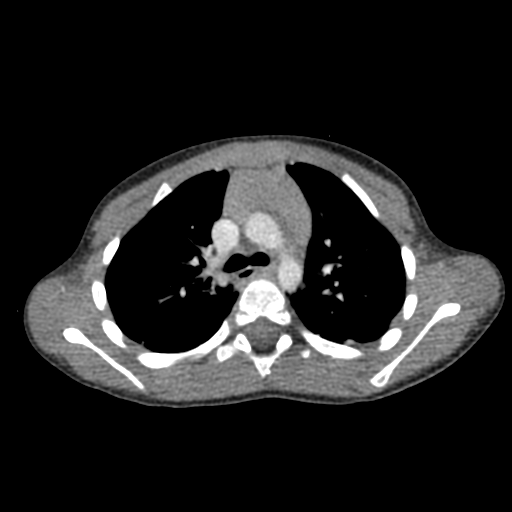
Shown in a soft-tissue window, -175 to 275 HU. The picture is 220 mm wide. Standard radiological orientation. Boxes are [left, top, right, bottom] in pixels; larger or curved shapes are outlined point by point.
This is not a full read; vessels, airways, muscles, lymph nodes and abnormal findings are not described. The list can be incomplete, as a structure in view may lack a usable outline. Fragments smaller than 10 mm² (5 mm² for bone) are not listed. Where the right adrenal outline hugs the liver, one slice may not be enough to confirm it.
Transverse CT slice, male aged 2, with intravenous and oral contrast.
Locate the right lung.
Outline 209,171 225,171 227,174 221,213 211,225 211,241 200,245 199,252 189,263 194,267 204,264 198,277 204,281 209,279 208,293 213,295 217,288 230,287 236,293 235,301 217,330 205,341 184,351 155,351 130,338 116,322 106,293 106,273 122,239 132,228 183,182.
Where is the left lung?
Outline 299,163 314,166 337,178 390,234 399,249 405,279 403,301 385,330 374,339 328,339 307,327 292,304 292,296 306,287 306,258 313,233 312,209 288,170 288,167 with a hole 325,261 338,261 342,266 321,279 314,272 with a hole 325,287 341,291 344,300 323,296 321,290.
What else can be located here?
- Thymus: outline 265,167 274,167 285,172 296,184 307,204 311,228 303,248 290,241 277,219 269,212 253,210 241,222 229,219 223,213 231,174 242,168
- Esophagus: [234, 265, 276, 283]
- Spinal canal: [249, 320, 277, 349]
- Skeleton: outline 70,327 74,327 79,330 96,347 129,371 141,383 143,387 138,387 126,375 115,368 90,347 83,344 72,343 68,341 65,338 63,332 66,328; [92, 281, 105, 309]; [102, 319, 125, 347]; [103, 237, 119, 264]; outline 225,321 227,322 229,330 227,335 218,345 206,353 187,355 177,359 166,367 160,368 149,367 143,364 138,358 141,354 147,352 161,354 182,354 189,352 208,341 221,328; [153, 183, 170, 204]; [217, 334, 250, 361]; [236, 279, 289, 324]; outline 285,334 289,336 291,343 274,359 268,368 269,373 262,375 256,367 251,356 257,358 272,356 277,351 276,344 279,339; [302, 350, 308, 357]; outline 304,332 316,335 324,340 335,344 348,346 357,350 360,352 360,354 351,358 338,358 333,357 329,354 322,353 310,344 304,336; outline 346,174 365,192 371,200 378,213 376,216 371,212 353,189 344,181 342,178; outline 445,303 457,303 460,307 459,311 454,315 443,317 435,322 417,343 398,362 389,375 387,381 381,386 374,385 370,380 391,363 413,342 433,317 438,308; [379, 328, 401, 350]; [402, 246, 415, 279]; [403, 294, 417, 319]
- Outer skin contour: outline 266,134 328,140 377,160 405,183 427,222 443,240 484,257 497,269 505,287 501,307 484,333 462,356 411,387 358,403 260,399 212,406 161,407 122,399 82,384 56,368 36,350 24,323 27,299 36,284 72,252 94,210 117,184 144,166 184,148 223,138